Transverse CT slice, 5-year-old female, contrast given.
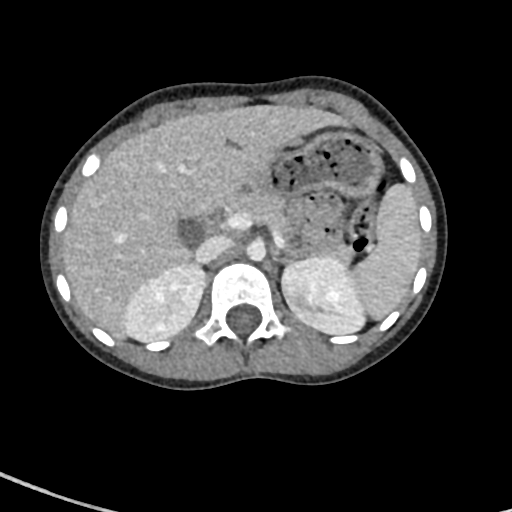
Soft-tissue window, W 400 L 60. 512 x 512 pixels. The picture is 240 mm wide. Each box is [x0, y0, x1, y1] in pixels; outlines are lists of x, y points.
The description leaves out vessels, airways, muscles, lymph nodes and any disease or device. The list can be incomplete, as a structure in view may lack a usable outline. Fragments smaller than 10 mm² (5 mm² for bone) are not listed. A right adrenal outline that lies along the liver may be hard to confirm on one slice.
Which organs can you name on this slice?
Liver, right kidney, gallbladder, duodenum, spinal canal, pancreas, stomach, left kidney, small intestine, large intestine and spleen.
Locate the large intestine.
Outline 385,175 387,176 389,182 377,205 373,239 364,250 357,253 350,246 351,236 348,230 352,209 358,200 365,199 375,189 382,177.
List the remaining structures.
- Liver: outline 256,106 318,108 351,124 317,129 275,150 218,206 198,212 177,211 172,217 171,227 189,259 170,265 140,282 123,307 121,324 126,336 123,339 111,336 81,310 66,278 63,241 67,219 76,198 110,153 132,137 177,118
- Right kidney: outline 181,264 195,265 205,275 205,285 193,317 179,333 168,339 147,342 134,338 128,333 123,322 131,296 148,280
- Gallbladder: [174, 212, 208, 250]
- Duodenum: [201, 207, 224, 224]; [239, 178, 257, 191]
- Spinal canal: [226, 304, 261, 336]
- Pancreas: outline 239,194 266,194 278,198 282,202 285,209 287,231 284,232 280,230 259,215 250,211 240,210 229,215 227,212 228,205 230,201; [326, 247, 350, 263]
- Stomach: outline 330,130 348,130 377,148 381,174 367,194 356,196 330,187 318,187 283,196 262,184 261,171 269,158
- Left kidney: outline 310,258 335,260 350,273 366,313 365,323 360,330 343,335 324,333 306,324 291,310 282,291 284,269 294,262
- Small intestine: outline 316,190 333,192 341,199 345,210 343,243 328,248 321,255 290,259 284,250 284,239 289,233 286,204 293,198
- Spleen: outline 397,184 407,186 415,200 420,229 420,254 417,269 406,292 386,316 376,320 368,313 353,271 376,248 380,204 385,193
- Skeleton: [55, 207, 67, 231]; [57, 275, 70, 300]; [82, 155, 99, 176]; [93, 328, 113, 345]; [147, 341, 168, 351]; outline 233,264 256,269 266,279 273,311 279,323 287,329 281,336 274,333 269,337 261,336 249,341 249,337 262,322 262,315 257,306 247,302 233,305 226,312 225,322 235,335 234,338 221,335 208,344 196,335 196,332 207,323 212,314 214,278 221,270; [331, 335, 356, 343]; [380, 311, 398, 330]; [400, 158, 415, 182]; [413, 268, 426, 293]; [419, 206, 431, 231]
- Outer skin contour: outline 307,75 348,82 375,98 406,131 437,180 445,207 447,247 439,286 419,324 398,347 370,367 338,381 313,385 249,379 206,389 171,389 128,376 91,355 74,339 55,311 40,265 40,228 44,209 71,158 119,111 161,88 193,82 262,82